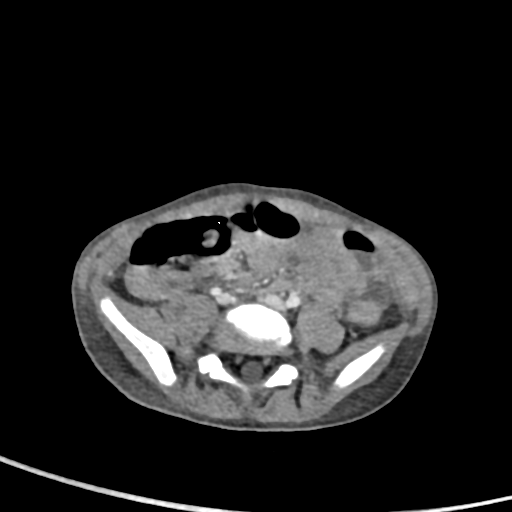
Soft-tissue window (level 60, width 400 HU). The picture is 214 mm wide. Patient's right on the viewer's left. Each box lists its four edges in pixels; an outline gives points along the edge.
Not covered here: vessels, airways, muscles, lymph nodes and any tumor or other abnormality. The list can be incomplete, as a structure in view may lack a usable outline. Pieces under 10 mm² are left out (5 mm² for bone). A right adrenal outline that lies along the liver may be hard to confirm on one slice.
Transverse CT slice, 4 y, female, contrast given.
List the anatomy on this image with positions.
- Large intestine: outline (254, 198) (265, 198) (296, 215) (301, 223) (301, 233) (290, 240) (257, 234) (239, 237) (226, 256) (208, 265) (196, 286) (170, 299) (149, 301) (127, 291) (124, 282) (126, 255) (134, 238) (149, 224) (228, 210); outline (347, 228) (358, 230) (375, 244) (381, 257) (390, 291) (390, 302) (387, 310) (378, 322) (370, 327) (352, 324) (345, 316) (361, 278) (356, 261) (340, 242) (340, 235)
- Small intestine: outline (303, 222) (345, 226) (338, 240) (354, 261) (359, 280) (341, 315) (337, 316) (332, 308) (301, 291) (275, 290) (251, 294) (205, 276) (208, 267) (227, 257) (240, 238) (260, 236) (281, 241) (296, 240) (303, 232)
- Skeleton: outline (106, 298) (111, 301) (116, 309) (131, 325) (156, 341) (165, 350) (175, 375) (175, 379) (171, 384) (166, 385) (160, 382) (143, 354) (102, 311) (101, 301); outline (210, 354) (215, 355) (219, 359) (223, 369) (235, 380) (238, 385) (228, 381) (212, 378) (208, 372) (202, 373) (199, 370) (198, 360); outline (244, 304) (259, 304) (280, 314) (289, 328) (291, 336) (290, 340) (284, 345) (279, 345) (272, 339) (259, 340) (249, 337) (237, 328) (226, 317) (230, 310); left=265, top=364, right=297, bottom=387; outline (379, 345) (382, 347) (383, 351) (378, 358) (361, 375) (349, 384) (342, 387) (340, 387) (335, 382) (348, 364)
- Outer skin contour: outline (225, 183) (297, 189) (319, 195) (394, 232) (424, 259) (437, 293) (431, 333) (409, 380) (381, 408) (360, 419) (316, 430) (226, 430) (144, 407) (120, 392) (94, 365) (80, 339) (72, 306) (72, 277) (83, 250) (97, 235) (123, 220) (154, 210) (196, 190)